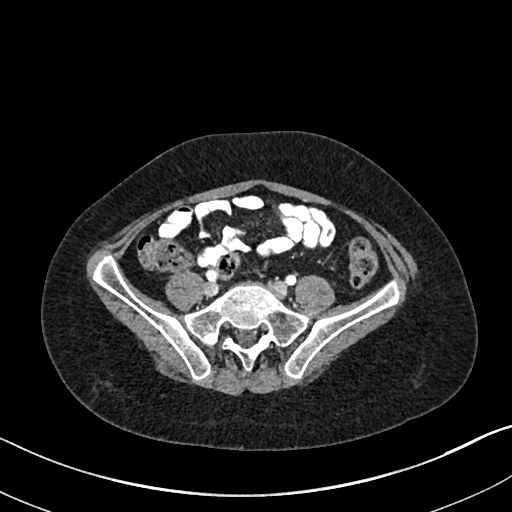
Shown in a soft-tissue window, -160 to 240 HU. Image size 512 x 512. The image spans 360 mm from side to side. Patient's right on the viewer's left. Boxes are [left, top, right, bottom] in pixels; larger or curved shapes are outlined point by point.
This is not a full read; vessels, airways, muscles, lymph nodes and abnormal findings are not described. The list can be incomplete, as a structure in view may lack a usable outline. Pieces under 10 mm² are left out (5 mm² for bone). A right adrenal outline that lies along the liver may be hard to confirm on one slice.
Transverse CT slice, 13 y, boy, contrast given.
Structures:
- Small intestine: outline 245,195 251,195 259,198 263,202 263,205 258,208 248,208 232,202 230,204 230,214 223,209 216,209 204,214 201,217 203,229 209,234 207,237 201,238 199,236 201,227 195,213 191,215 191,221 175,236 161,237 159,235 159,227 161,224 179,206 187,206 193,209 201,202 230,200; outline 224,226 229,226 244,232 245,233 240,236 238,240 246,246 250,247 250,249 244,252 236,248 233,251 221,253 216,257 213,264 208,263 206,265 200,266 196,260 197,253 206,245 217,245 223,237 222,229; outline 277,203 293,206 312,206 320,209 335,227 335,232 329,245 325,247 318,243 314,247 309,247 303,245 300,241 281,253 268,257 260,257 256,252 256,248 260,244 268,239 282,237 286,234 282,221 272,207
- Large intestine: [136, 234, 195, 272]; [215, 253, 239, 279]; [349, 236, 378, 289]
- Bones: outline 106,256 110,256 113,259 127,287 143,304 154,311 171,316 179,322 188,337 205,357 209,365 207,375 200,379 195,379 184,359 156,327 131,305 93,278 98,264; outline 239,286 263,288 285,308 307,318 304,329 288,344 270,341 255,357 249,371 244,368 242,359 234,351 222,346 225,340 230,338 242,349 252,347 269,331 266,323 262,321 255,327 239,327 227,319 217,328 216,341 206,343 192,333 185,321 187,315 206,308; outline 391,282 395,282 399,292 396,303 341,330 313,355 299,377 295,378 287,374 285,370 287,362 308,337 317,321 356,308 371,299
- Skin surface: outline 280,130 326,136 361,153 393,177 440,228 461,266 477,324 475,358 465,382 450,399 423,417 368,439 324,449 240,451 177,445 134,435 104,421 65,386 44,342 40,317 42,293 48,268 60,242 88,207 166,150 211,134